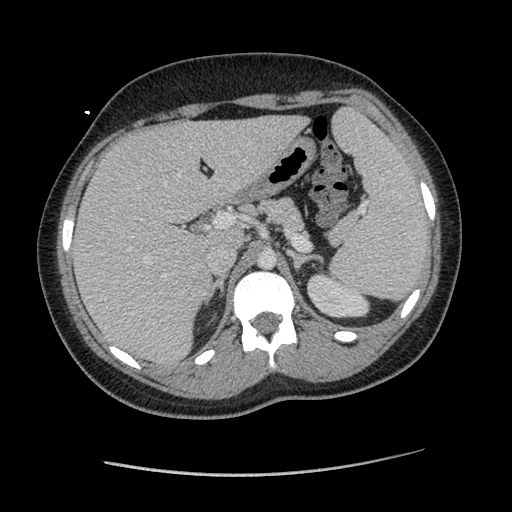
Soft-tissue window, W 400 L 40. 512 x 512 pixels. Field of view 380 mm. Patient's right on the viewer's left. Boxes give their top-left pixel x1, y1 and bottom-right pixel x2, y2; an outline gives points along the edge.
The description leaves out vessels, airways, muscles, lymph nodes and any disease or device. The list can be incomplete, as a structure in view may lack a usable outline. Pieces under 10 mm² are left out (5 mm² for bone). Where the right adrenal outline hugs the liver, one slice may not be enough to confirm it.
CT, axial slice, 16 y, male, contrast-enhanced.
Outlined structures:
The spinal canal is at outline [262, 313, 272, 313, 278, 317, 278, 324, 272, 331, 263, 333, 253, 325, 252, 321]. Liver at outline [269, 116, 309, 119, 233, 205, 219, 239, 215, 276, 191, 320, 192, 339, 188, 352, 178, 361, 155, 362, 120, 347, 88, 313, 74, 269, 76, 225, 85, 192, 100, 160, 116, 142, 140, 128]. Spleen: outline [343, 107, 359, 112, 396, 147, 419, 191, 426, 224, 425, 251, 417, 279, 403, 297, 363, 293, 346, 285, 330, 271, 340, 248, 364, 219, 371, 204, 354, 157, 343, 150, 334, 137, 333, 118]. Stomach: outline [299, 136, 310, 138, 315, 143, 316, 153, 310, 164, 298, 176, 273, 195, 240, 203, 239, 199]. The pancreas is at outline [283, 197, 287, 197, 292, 201, 303, 221, 303, 231, 293, 233, 289, 237, 287, 237, 284, 234, 282, 228, 278, 224, 270, 223, 267, 220, 267, 216, 263, 214, 260, 210, 261, 202, 270, 199, 276, 200]. Large intestine at outline [320, 113, 324, 113, 329, 118, 333, 142, 348, 165, 349, 172, 349, 205, 329, 228, 324, 228, 316, 222, 319, 208, 311, 196, 314, 175, 320, 162, 321, 144, 311, 132, 310, 125, 312, 119]. Right adrenal gland: outline [220, 278, 225, 279, 223, 283, 225, 292, 224, 294, 222, 295, 221, 291, 218, 289, 212, 296, 209, 303, 206, 305, 205, 301, 208, 293, 216, 281]. The left kidney is at outline [317, 275, 327, 276, 359, 294, 367, 303, 366, 311, 361, 315, 339, 317, 328, 315, 322, 311, 312, 301, 308, 291, 309, 280, 313, 276]. The skeleton is at outline [65, 220, 70, 220, 73, 223, 71, 228, 71, 241, 67, 249, 64, 248, 62, 242, 62, 232]; outline [111, 347, 115, 347, 125, 352, 138, 364, 139, 367, 133, 367, 116, 357, 110, 350]; x1=195 y1=350 x2=214 y2=364; outline [259, 272, 274, 274, 282, 278, 289, 287, 293, 298, 290, 318, 296, 340, 292, 343, 280, 344, 274, 350, 273, 365, 270, 364, 270, 354, 267, 350, 257, 347, 246, 351, 243, 348, 243, 325, 234, 309, 234, 292, 238, 284, 246, 276] with a hole [265, 310, 283, 316, 283, 320, 278, 326, 279, 331, 270, 343, 261, 336, 257, 337, 256, 330, 247, 321]; outline [339, 331, 350, 331, 354, 333, 356, 336, 350, 341, 343, 341, 335, 336, 335, 334]; outline [416, 290, 419, 291, 419, 295, 416, 302, 408, 313, 402, 317, 401, 311, 403, 305, 406, 300]; outline [423, 183, 429, 190, 433, 199, 434, 215, 432, 218, 429, 216, 424, 205, 423, 195, 421, 191, 421, 185]. The outer skin contour is at outline [241, 52, 303, 54, 343, 64, 370, 78, 409, 112, 437, 145, 455, 186, 461, 217, 459, 268, 447, 310, 427, 349, 405, 370, 377, 385, 339, 397, 288, 399, 221, 419, 155, 415, 131, 407, 102, 390, 83, 372, 65, 347, 50, 316, 40, 283, 36, 255, 40, 221, 62, 167, 98, 112, 123, 86, 173, 62].